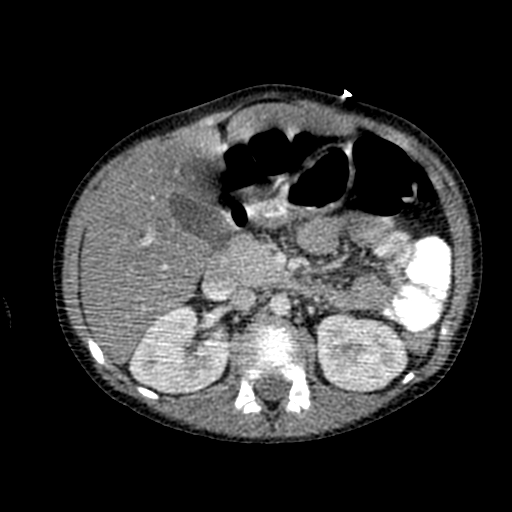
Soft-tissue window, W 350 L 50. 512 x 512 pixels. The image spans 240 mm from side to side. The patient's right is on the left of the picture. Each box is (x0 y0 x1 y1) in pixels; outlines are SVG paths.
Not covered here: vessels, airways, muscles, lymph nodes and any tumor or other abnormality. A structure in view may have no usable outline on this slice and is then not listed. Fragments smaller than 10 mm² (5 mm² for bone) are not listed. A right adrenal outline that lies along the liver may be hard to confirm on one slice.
Axial CT image, male aged 5, IV and oral contrast given.
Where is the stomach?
Outline M336 146L348 152L352 165L351 182L336 208L272 224H259L254 220L252 208L255 204L275 193L314 158Z.
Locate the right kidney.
Outline M182 306L202 310L221 321L225 327L228 356L222 374L208 385L170 394L140 383L130 372V362L153 322Z.
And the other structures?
Liver: outline M258 102H290L323 108L344 116L351 122L352 129L347 134H328L290 126L259 129L238 141L225 156L221 170L223 202L220 205L216 207L209 201L176 190L167 195L168 209L174 222L209 247L207 259L193 297L159 315L147 327L127 362L121 367L117 365L103 351L88 326L79 285L84 232L102 182L122 159L146 142L199 120L215 119Z
Gallbladder: outline M173 192L183 194L217 209L229 224L231 230L229 239L223 244L204 241L183 227L170 210L168 198Z
Duodenum: (202 246 244 300); (231 205 249 229); outline M296 281H309L342 288L350 293L354 301V306L351 309H342L325 299L293 292L290 289V287Z
Large bowel: outline M274 128H296L323 134L332 138L334 143L306 161L261 199L231 201L223 183L224 166L230 151L246 138Z; outline M367 133L379 134L396 142L424 167L449 216L450 228L447 232L415 233L399 219L366 211L359 205L354 194L352 147L355 138Z; (402 329 433 362)
Pancreas: (228 235 284 286)
Small bowel: outline M343 213L392 220L399 222L415 237L434 234L444 239L451 260L449 290L445 306L433 323L421 329H409L384 315L359 309L344 278L321 256L305 251L298 244L297 229L302 223Z
Left kidney: outline M333 314L360 316L391 326L405 348L406 363L403 369L388 383L370 391H350L331 383L320 363L317 330L320 323Z
Bone: (89 340 103 363); (138 388 157 398); outline M244 380L251 387L254 396L253 400L259 407L257 411L245 413L243 410V406L238 408L235 405V402L240 392L242 381Z; outline M268 327L274 330L284 328L282 332L287 334L288 341L291 344V350L286 352L291 358L288 363L300 367L305 375L304 378L309 392V405L307 408L301 406L298 412L287 408L290 401L289 394L293 381L282 372L281 369L285 366L283 364L272 365V361H261L258 363L261 355L258 352L262 349L258 346V340L264 339L263 336L267 333L264 329L267 330Z; (404 374 411 382)
Body surface (skin): outline M261 84H289L350 96L411 122L444 151L459 172L473 201L481 234L482 275L477 306L461 349L445 375L426 393L380 419L344 433L309 441H223L180 431L133 411L102 390L81 366L64 337L55 304L53 251L58 226L70 197L94 163L122 138L156 119Z